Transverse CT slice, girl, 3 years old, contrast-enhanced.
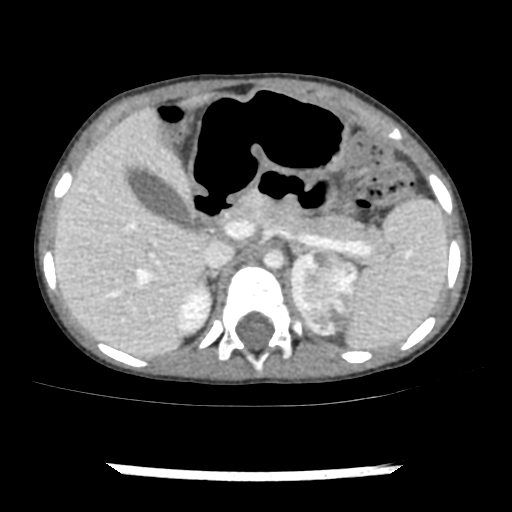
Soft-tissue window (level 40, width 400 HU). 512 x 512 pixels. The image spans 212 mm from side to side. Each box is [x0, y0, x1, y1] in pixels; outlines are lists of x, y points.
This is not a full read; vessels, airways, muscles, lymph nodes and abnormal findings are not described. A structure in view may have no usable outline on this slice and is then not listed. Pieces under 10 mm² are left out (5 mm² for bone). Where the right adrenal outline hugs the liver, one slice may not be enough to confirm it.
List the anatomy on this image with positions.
Liver at outline 142,109 149,109 155,116 161,135 181,164 189,194 186,195 157,172 134,162 127,163 122,169 125,187 152,216 205,238 200,277 180,297 174,310 174,327 180,343 173,350 157,356 127,353 92,334 66,304 54,261 60,207 80,164 116,124; [180, 91, 230, 109]. Gallbladder: outline 129,165 141,166 169,183 178,191 192,211 202,215 208,221 207,228 202,232 191,231 167,221 145,208 126,184 124,170. Large intestine at [154, 102, 192, 149]; outline 358,130 369,130 388,142 414,171 417,183 406,198 377,211 360,211 350,202 343,177 342,160 349,137. Right kidney: [176, 285, 210, 335]. Duodenum at outline 193,190 196,190 207,196 220,199 229,199 235,202 227,211 217,219 212,219 200,211 194,210 191,207 189,200. The stomach is at outline 257,87 314,102 335,111 344,119 345,137 335,166 324,173 265,166 244,192 229,198 197,189 191,180 190,162 203,110 217,98 243,96. Right adrenal gland: [203, 269, 218, 283]. Pancreas: outline 252,194 306,216 342,218 376,228 390,252 379,261 367,262 365,260 372,250 367,240 345,240 323,234 295,233 271,225 264,228 247,219 230,214 237,205. The spinal canal is at [236, 312, 274, 350]. Small intestine at outline 265,168 303,175 329,177 333,181 336,192 334,206 328,212 317,215 295,210 261,194 256,189 255,182. Left kidney at outline 312,251 343,258 352,263 357,270 357,282 347,320 342,330 332,337 319,336 309,329 300,316 291,293 292,264 299,255. Spleen: outline 416,199 434,202 445,225 448,259 438,298 419,325 400,341 384,347 352,348 344,337 360,274 365,268 390,256 392,247 385,238 384,221 395,208. Bones at [44, 253, 55, 288]; [54, 173, 71, 197]; [99, 344, 144, 366]; outline 246,267 265,270 279,285 282,303 289,317 287,327 289,353 287,355 281,346 269,344 275,332 275,325 267,314 258,310 248,311 236,322 235,333 243,346 232,349 227,358 222,359 219,355 220,343 226,333 224,328 211,343 205,347 200,346 214,322 222,320 234,277; [343, 351, 370, 363]; [391, 132, 399, 137]; [402, 318, 434, 349]; [430, 175, 451, 212]; [447, 242, 460, 286]. Skin surface: outline 287,73 330,78 368,94 408,124 447,171 467,217 472,250 467,294 453,323 432,346 403,365 326,383 217,386 171,382 123,373 91,358 67,337 54,320 40,291 34,263 34,234 42,196 73,136 100,106 139,86 200,74.